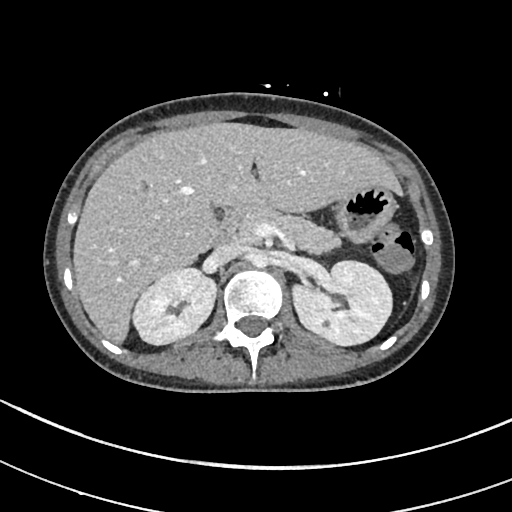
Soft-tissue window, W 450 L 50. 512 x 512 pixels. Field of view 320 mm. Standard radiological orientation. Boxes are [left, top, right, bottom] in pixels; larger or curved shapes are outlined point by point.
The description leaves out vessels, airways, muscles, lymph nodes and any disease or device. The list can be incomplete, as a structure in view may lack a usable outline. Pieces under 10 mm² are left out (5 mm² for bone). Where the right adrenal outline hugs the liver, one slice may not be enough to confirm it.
Axial CT image, 16-year-old girl, with contrast.
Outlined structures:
- Spinal canal: [240, 315, 265, 336]
- Liver: outline 216,123 298,129 356,144 374,152 388,165 403,194 385,185 367,184 344,193 322,208 301,212 264,206 231,215 224,205 214,204 209,218 219,229 211,246 193,262 160,274 141,289 131,305 125,337 121,344 116,345 101,333 84,309 76,283 74,244 88,193 112,162 144,139 159,133; 125.9 cm²
- Gallbladder: [212, 205, 227, 224]
- Stomach: outline 372,186 381,187 389,191 395,201 395,209 389,220 370,238 362,243 355,243 345,237 338,228 333,216 333,209 336,202 344,196 356,190; 10.1 cm²
- Pancreas: outline 264,208 298,216 331,230 341,239 341,248 329,253 313,255 293,243 288,236 266,222 258,223 254,227 253,232 262,238 260,244 253,245 244,241 240,235 243,223 252,214; 9.5 cm²
- Duodenum: outline 245,212 250,213 239,226 238,234 240,240 238,242 214,248 214,242 223,227 234,217; 2.4 cm²
- Large intestine: [368, 220, 416, 274]; 7.5 cm²
- Right kidney: outline 186,267 197,268 215,282 217,291 211,313 200,327 182,339 157,346 143,341 132,322 132,311 139,296 146,287 164,274; 19.0 cm²
- Left kidney: outline 342,260 354,260 372,267 383,277 392,296 390,314 381,329 371,339 347,346 332,343 305,327 292,300 292,286 300,284 329,296 347,310 349,304 346,296 330,273 333,265; 22.3 cm²
- Bones: [64, 268, 72, 288]; [68, 213, 76, 223]; [102, 340, 121, 353]; outline 251,270 269,274 279,284 281,290 281,305 275,315 266,318 248,314 233,323 235,328 252,338 257,337 266,328 271,329 273,341 259,349 254,378 248,349 245,346 234,347 227,338 215,339 228,322 224,301 224,291 227,285 237,274; [380, 336, 396, 349]; [421, 281, 429, 299]; [422, 230, 432, 244]
- Skin surface: outline 220,92 280,94 332,104 390,132 419,159 431,176 453,235 453,283 443,314 431,334 390,373 361,385 326,391 169,391 113,375 95,363 66,330 48,293 42,259 50,212 66,175 84,151 125,116 161,102